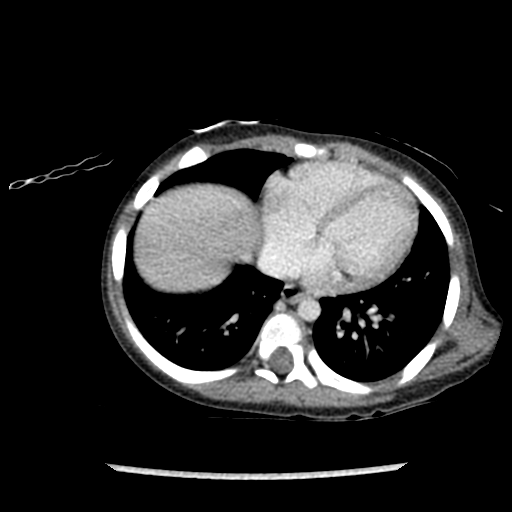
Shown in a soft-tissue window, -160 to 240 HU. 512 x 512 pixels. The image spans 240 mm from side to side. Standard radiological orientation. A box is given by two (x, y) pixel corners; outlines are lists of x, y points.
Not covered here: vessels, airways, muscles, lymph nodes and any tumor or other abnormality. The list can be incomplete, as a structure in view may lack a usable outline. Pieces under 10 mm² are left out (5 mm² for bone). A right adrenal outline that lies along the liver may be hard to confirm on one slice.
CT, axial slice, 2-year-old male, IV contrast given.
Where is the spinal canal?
At (269, 348)-(293, 373).
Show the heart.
Outline (320, 159) (346, 161) (385, 174) (401, 184) (415, 202) (417, 225) (407, 253) (385, 279) (371, 287) (341, 294) (325, 293) (285, 277) (264, 263) (263, 203) (268, 186) (277, 174).
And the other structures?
- Right lung: outline (129, 253) (137, 277) (147, 288) (186, 301) (213, 291) (239, 266) (250, 266) (282, 285) (255, 338) (236, 361) (216, 369) (194, 369) (162, 354) (136, 324) (124, 293) (124, 267) with a hole (235, 311) (240, 313) (236, 324) (238, 328) (232, 327) (230, 335) (224, 336) (217, 328) with a hole (184, 324) (188, 328) (176, 345) (173, 332); outline (232, 150) (271, 152) (281, 154) (289, 161) (273, 170) (265, 178) (255, 197) (229, 183) (199, 180) (193, 177) (161, 188) (161, 184) (176, 172) (201, 164) (217, 154)
- Liver: outline (195, 184) (231, 188) (249, 199) (259, 220) (258, 242) (254, 251) (233, 265) (217, 283) (190, 290) (165, 291) (147, 282) (136, 265) (134, 242) (138, 223) (156, 199) (172, 190)
- Esophagus: (280, 284)-(304, 303)
- Left lung: outline (424, 209) (435, 221) (447, 252) (449, 280) (441, 318) (426, 343) (396, 371) (379, 379) (347, 377) (334, 370) (316, 348) (314, 325) (322, 314) (320, 302) (323, 298) (366, 292) (394, 275) (412, 251) (419, 232) (420, 213) with a hole (361, 298) (376, 303) (382, 313) (388, 310) (396, 315) (391, 324) (386, 324) (390, 332) (388, 337) (381, 327) (378, 330) (369, 326) (365, 329) (370, 344) (367, 360) (360, 337) (354, 341) (346, 335) (338, 340) (334, 333) (335, 321) (344, 305) (353, 311) (365, 310) (366, 305) (359, 303)
- Bones: (112, 230)-(125, 279); outline (129, 324) (156, 352) (168, 361) (181, 368) (202, 372) (222, 372) (226, 370) (231, 370) (232, 372) (225, 377) (206, 382) (188, 383) (180, 381) (157, 366) (145, 354) (133, 338) (128, 325); (134, 177)-(157, 207); (179, 147)-(206, 167); (256, 370)-(277, 382); outline (278, 314) (289, 316) (299, 330) (299, 338) (295, 343) (301, 347) (303, 363) (316, 382) (313, 387) (307, 386) (300, 379) (287, 381) (287, 376) (294, 366) (293, 355) (287, 346) (276, 346) (266, 358) (262, 357) (260, 354) (261, 333) (263, 328) (271, 318); (295, 144)-(316, 157); outline (312, 350) (314, 350) (321, 361) (336, 374) (367, 388) (367, 390) (363, 393) (352, 393) (322, 383) (318, 378) (316, 371) (308, 357); outline (429, 345) (434, 346) (429, 359) (412, 378) (403, 382) (402, 379) (405, 375) (405, 369) (407, 365) (422, 350); outline (405, 177) (407, 177) (417, 184) (431, 197) (441, 209) (450, 227) (452, 235) (451, 243) (447, 240) (440, 226) (430, 211) (413, 190) (404, 182); (444, 278)-(459, 325)
- Skin surface: outline (228, 119) (358, 137) (403, 152) (428, 168) (447, 188) (461, 210) (483, 288) (498, 317) (497, 337) (485, 363) (464, 381) (414, 407) (335, 421) (274, 418) (206, 407) (174, 394) (144, 373) (118, 342) (104, 308) (101, 268) (106, 235) (120, 202) (159, 155) (188, 134)